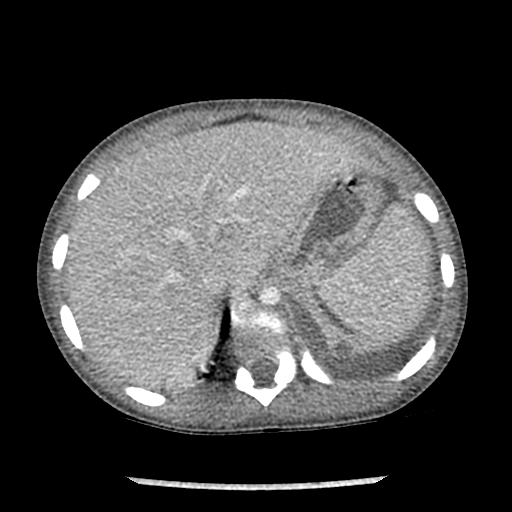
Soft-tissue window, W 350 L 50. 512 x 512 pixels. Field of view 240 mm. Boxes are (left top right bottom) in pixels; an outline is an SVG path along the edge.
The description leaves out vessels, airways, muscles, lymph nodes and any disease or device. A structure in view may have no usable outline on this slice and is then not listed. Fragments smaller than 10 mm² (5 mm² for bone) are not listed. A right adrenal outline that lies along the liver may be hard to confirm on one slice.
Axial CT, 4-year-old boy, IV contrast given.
Structures:
Liver at outline M243 123L280 124L331 134L369 153L387 174L355 171L323 182L298 214L261 276L220 290L213 344L191 385L178 393L148 389L104 368L86 349L76 320L69 281V247L74 221L92 193L128 158L173 140Z. Spinal canal: (250 360 276 383). Stomach: outline M357 176L375 178L383 183L379 213L365 239L330 265L298 276L268 281L317 199L335 183Z. Spleen: outline M392 203L404 205L423 233L427 294L421 312L412 322L389 333L371 334L343 322L316 290L323 278L335 274L366 246Z. Bones: (52 234 68 268); outline M64 305L72 313L75 324L78 329L82 343V346L80 348L76 347L63 328L60 311Z; (78 174 99 199); (126 387 164 406); outline M283 351L288 352L294 361V374L291 380L273 397L267 405H264L252 395L237 387L235 382L237 372L240 368H244L253 380L252 386L255 389L274 388L277 385L274 377L279 367V358L277 356Z; (253 313 280 331); (302 351 329 383); outline M432 338L434 342V349L425 363L411 375L398 379V374L407 363Z; (415 193 438 221); (441 254 454 286). Skin surface at outline M228 98L306 100L357 114L399 142L426 170L445 198L457 225L465 259V322L457 346L440 374L420 395L397 411L368 423L307 431L236 435L169 431L134 421L104 402L74 372L53 339L40 305L36 268L46 218L69 175L104 138L142 115L186 102Z.